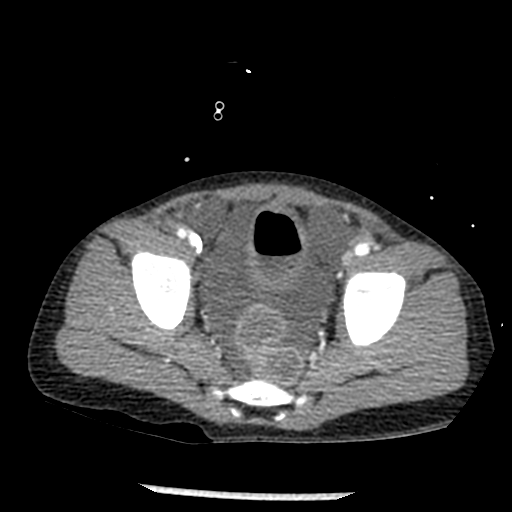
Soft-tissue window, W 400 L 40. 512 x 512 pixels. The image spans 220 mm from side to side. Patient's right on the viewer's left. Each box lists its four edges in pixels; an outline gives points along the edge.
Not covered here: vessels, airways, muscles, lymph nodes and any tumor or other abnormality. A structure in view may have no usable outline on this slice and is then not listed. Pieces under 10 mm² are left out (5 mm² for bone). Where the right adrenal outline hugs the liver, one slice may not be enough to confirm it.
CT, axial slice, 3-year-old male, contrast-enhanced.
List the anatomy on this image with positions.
- Large bowel: outline (253, 304) (265, 304) (278, 311) (285, 318) (288, 329) (285, 336) (279, 341) (264, 345) (251, 354) (245, 355) (238, 346) (235, 332) (241, 314) (247, 307)
- Bladder: outline (266, 204) (277, 204) (289, 209) (299, 220) (306, 239) (306, 254) (299, 273) (290, 284) (273, 291) (262, 289) (257, 285) (251, 275) (247, 255) (250, 222) (254, 213)
- Rectum: outline (272, 346) (293, 347) (299, 352) (303, 360) (303, 369) (294, 383) (289, 385) (273, 383) (261, 379) (253, 374) (251, 370) (251, 361) (254, 355) (262, 348)
- Bone: outline (140, 252) (181, 260) (189, 270) (189, 294) (186, 308) (180, 322) (172, 329) (162, 328) (153, 323) (141, 308) (132, 273) (132, 261) (134, 256); outline (255, 380) (263, 381) (275, 386) (291, 396) (291, 399) (286, 403) (260, 405) (251, 404) (236, 399) (228, 393) (228, 391) (231, 388); outline (366, 272) (393, 272) (403, 278) (405, 285) (401, 307) (390, 328) (379, 339) (367, 345) (356, 345) (351, 340) (346, 327) (344, 295) (349, 280) (358, 273)
- Body surface (skin): outline (252, 170) (304, 174) (349, 188) (429, 236) (472, 277) (487, 311) (491, 350) (475, 386) (445, 424) (424, 433) (369, 441) (221, 442) (184, 425) (150, 424) (117, 413) (69, 405) (48, 396) (39, 388) (28, 364) (30, 337) (47, 289) (74, 246) (109, 218) (172, 188) (207, 176)